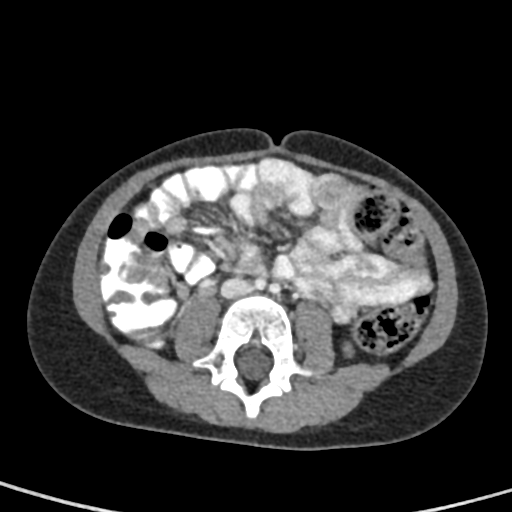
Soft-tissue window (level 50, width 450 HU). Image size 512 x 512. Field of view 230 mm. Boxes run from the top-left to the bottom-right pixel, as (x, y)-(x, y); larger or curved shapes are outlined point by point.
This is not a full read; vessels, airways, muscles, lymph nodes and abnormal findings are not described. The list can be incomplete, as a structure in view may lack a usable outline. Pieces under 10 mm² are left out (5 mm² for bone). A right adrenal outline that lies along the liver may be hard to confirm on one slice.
Axial CT, 5-year-old girl, with contrast.
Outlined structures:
The large intestine is at outline (120, 211) (130, 212) (147, 227) (169, 237) (170, 288) (178, 304) (167, 327) (167, 345) (157, 351) (144, 349) (119, 334) (103, 308) (98, 275) (100, 258) (108, 224); outline (371, 189) (382, 189) (395, 194) (410, 206) (423, 231) (425, 265) (420, 267) (407, 265) (379, 253) (350, 229) (346, 216) (347, 204) (356, 195); outline (425, 293) (434, 295) (429, 316) (416, 335) (402, 347) (387, 355) (375, 355) (363, 350) (355, 343) (350, 333) (350, 326) (355, 320) (376, 308) (396, 303) (401, 304). The small intestine is at outline (266, 156) (291, 162) (312, 174) (335, 172) (352, 182) (369, 186) (345, 204) (348, 230) (369, 252) (409, 268) (426, 268) (434, 284) (432, 288) (401, 302) (361, 305) (357, 315) (345, 324) (337, 323) (316, 301) (298, 292) (284, 279) (228, 277) (209, 296) (191, 294) (184, 300) (178, 298) (172, 288) (170, 235) (146, 224) (132, 208) (145, 202) (151, 190) (171, 174) (206, 166) (251, 164). Left kidney: (340, 340)-(355, 358). The skeleton is at outline (252, 296) (268, 298) (284, 310) (290, 326) (293, 361) (301, 370) (310, 372) (308, 375) (292, 373) (288, 379) (290, 389) (283, 390) (279, 396) (263, 399) (255, 417) (246, 414) (245, 404) (240, 397) (221, 389) (219, 383) (212, 383) (212, 372) (208, 367) (194, 365) (195, 361) (206, 357) (215, 348) (222, 321) (230, 307) with a hole (249, 341) (266, 345) (274, 356) (270, 380) (250, 396) (235, 380) (237, 371) (233, 364) (236, 349). Outer skin contour at outline (230, 128) (247, 128) (273, 135) (315, 131) (356, 144) (413, 180) (456, 225) (481, 276) (487, 308) (487, 335) (481, 367) (472, 387) (459, 405) (435, 426) (402, 441) (366, 447) (319, 450) (257, 447) (104, 421) (73, 406) (45, 379) (30, 349) (27, 309) (40, 263) (62, 224) (94, 188) (130, 162) (188, 136).